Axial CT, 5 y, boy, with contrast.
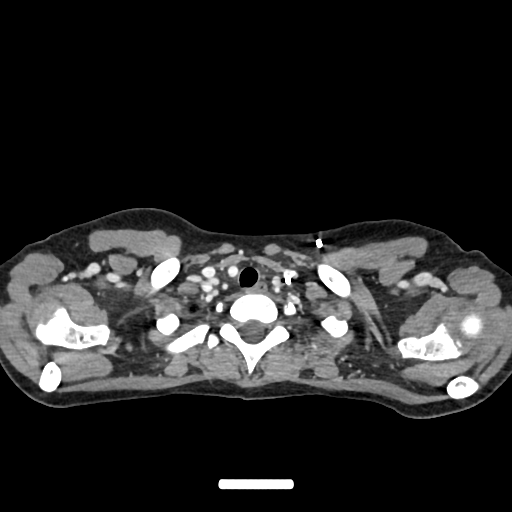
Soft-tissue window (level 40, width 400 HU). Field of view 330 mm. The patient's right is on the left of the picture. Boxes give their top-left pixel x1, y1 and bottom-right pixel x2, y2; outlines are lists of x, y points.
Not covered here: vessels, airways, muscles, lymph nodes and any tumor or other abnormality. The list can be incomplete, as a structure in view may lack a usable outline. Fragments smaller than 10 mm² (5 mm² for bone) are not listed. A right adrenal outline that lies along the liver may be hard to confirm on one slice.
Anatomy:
Spinal canal: x1=242 y1=322 x2=263 y2=342. Esophagus at x1=256 y1=282 x2=267 y2=291. The bones are at outline [59, 308, 63, 308, 69, 318, 79, 326, 106, 326, 109, 330, 106, 342, 104, 344, 98, 343, 79, 349, 44, 343, 36, 335, 36, 329, 39, 324, 45, 325]; x1=39 y1=362 x2=61 y2=391; x1=151 y1=257 x2=179 y2=289; x1=157 y1=314 x2=178 y2=334; outline [200, 325, 206, 325, 208, 327, 204, 338, 200, 343, 196, 343, 180, 352, 173, 352, 168, 349, 168, 346, 172, 342]; x1=208 y1=335 x2=217 y2=347; x1=218 y1=305 x2=221 y2=309; outline [224, 324, 230, 324, 233, 326, 238, 333, 239, 337, 247, 344, 257, 344, 261, 342, 276, 326, 279, 325, 285, 329, 288, 333, 288, 337, 284, 341, 266, 350, 256, 362, 253, 369, 250, 372, 248, 370, 245, 358, 238, 347, 234, 343, 225, 339, 220, 334, 220, 330]; x1=230 y1=294 x2=277 y2=323; x1=285 y1=302 x2=295 y2=314; x1=318 y1=264 x2=349 y2=296; x1=322 y1=316 x2=347 y2=337; outline [441, 324, 444, 326, 445, 332, 450, 337, 460, 353, 459, 355, 456, 357, 433, 360, 423, 359, 420, 357, 404, 357, 402, 355, 398, 347, 398, 343, 401, 340, 411, 337, 419, 339, 434, 332]; x1=447 y1=376 x2=477 y2=398; x1=462 y1=316 x2=480 y2=334. Skin surface: outline [133, 208, 165, 210, 202, 228, 229, 234, 310, 233, 353, 222, 387, 219, 406, 220, 438, 230, 510, 272, 510, 378, 484, 400, 467, 409, 429, 418, 408, 417, 370, 401, 324, 395, 242, 399, 175, 393, 71, 407, 40, 403, 1, 370, 1, 262, 27, 245, 61, 230].